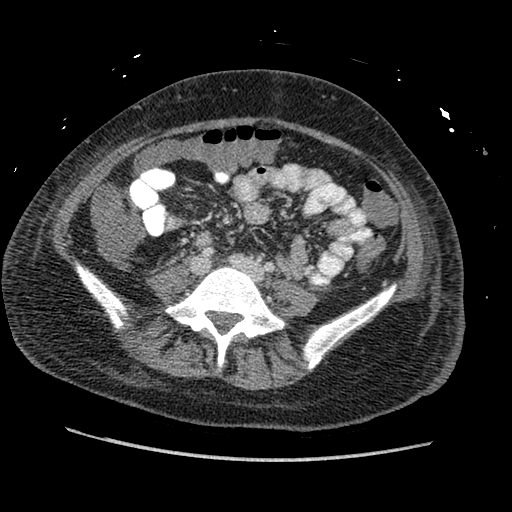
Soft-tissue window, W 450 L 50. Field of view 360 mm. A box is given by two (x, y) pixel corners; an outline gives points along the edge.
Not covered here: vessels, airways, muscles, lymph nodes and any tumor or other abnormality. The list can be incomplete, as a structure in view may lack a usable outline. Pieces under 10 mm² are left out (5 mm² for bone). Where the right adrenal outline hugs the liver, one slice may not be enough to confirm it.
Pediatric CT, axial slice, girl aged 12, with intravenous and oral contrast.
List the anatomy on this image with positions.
[{"structure": "large bowel", "location": ["outline (105, 183) (118, 186) (125, 191) (137, 209) (144, 226) (144, 234) (131, 265) (116, 266) (111, 264) (104, 259) (98, 248) (90, 218) (90, 201) (95, 190)", "outline (244, 124) (281, 128) (300, 144) (297, 148) (282, 147) (271, 163) (253, 161) (227, 175) (188, 157) (154, 166) (137, 175) (134, 172) (134, 156) (152, 142)", "outline (368, 178) (379, 180) (393, 194) (398, 205) (399, 222) (395, 235) (388, 247) (372, 269) (364, 274) (358, 271) (356, 258) (359, 249) (373, 233) (361, 199) (362, 185)"]},
{"structure": "small bowel", "location": ["outline (155, 168) (170, 170) (177, 176) (176, 183) (164, 190) (160, 195) (160, 199) (171, 212) (184, 219) (181, 228) (158, 237) (148, 232) (144, 224) (143, 214) (128, 192) (130, 186) (138, 177)", "outline (205, 231) (211, 233) (212, 242) (208, 246) (200, 248) (197, 247) (195, 245) (195, 240) (202, 232)", "outline (285, 163) (328, 171) (333, 180) (357, 201) (370, 228) (367, 238) (355, 245) (353, 253) (326, 288) (312, 287) (305, 279) (290, 278) (275, 260) (277, 251) (286, 252) (296, 234) (304, 236) (310, 263) (329, 243) (321, 221) (318, 218) (307, 219) (303, 215) (305, 200) (302, 196) (265, 187) (257, 199) (267, 206) (269, 215) (264, 222) (253, 224) (246, 219) (239, 204) (213, 179) (216, 175) (234, 178) (259, 166) (277, 167)"]},
{"structure": "bone", "location": ["outline (78, 266) (80, 266) (85, 271) (86, 270) (96, 278) (121, 303) (124, 308) (122, 311) (124, 313) (122, 313) (119, 309) (116, 311) (122, 323) (120, 326) (116, 327) (106, 307) (89, 290) (84, 283) (78, 271)", "outline (224, 267) (248, 275) (266, 307) (284, 324) (281, 328) (252, 337) (243, 332) (237, 333) (229, 341) (220, 366) (218, 345) (208, 329) (195, 331) (188, 324) (175, 318) (182, 311) (180, 309) (174, 313) (169, 313) (166, 309) (182, 302) (209, 274) with a hole (207, 307) (220, 312) (236, 311) (244, 318) (236, 328) (220, 336) (215, 331) (215, 326) (202, 314)", "outline (392, 286) (395, 286) (395, 288) (388, 300) (382, 306) (366, 320) (338, 338) (321, 355) (320, 359) (313, 367) (308, 367) (310, 362) (304, 349) (310, 338) (319, 328) (356, 310)"]},
{"structure": "body surface (skin)", "location": ["outline (254, 68) (320, 78) (352, 92) (372, 106) (393, 127) (429, 174) (449, 210) (457, 233) (463, 266) (464, 329) (461, 349) (451, 373) (432, 393) (360, 425) (300, 433) (201, 427) (159, 417) (99, 397) (41, 371) (21, 351) (10, 326) (1, 295) (1, 256) (30, 201) (62, 160) (107, 121) (161, 88) (200, 74)"]}]